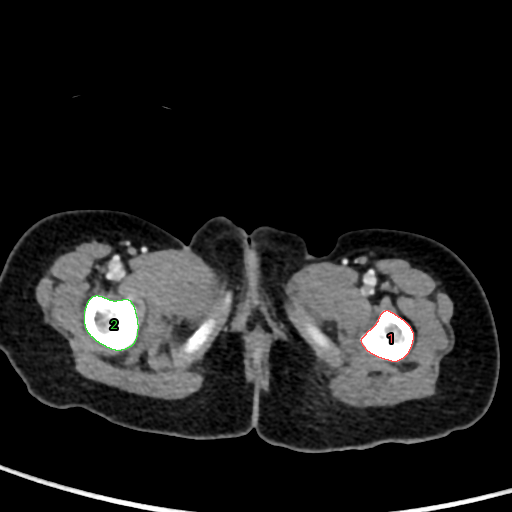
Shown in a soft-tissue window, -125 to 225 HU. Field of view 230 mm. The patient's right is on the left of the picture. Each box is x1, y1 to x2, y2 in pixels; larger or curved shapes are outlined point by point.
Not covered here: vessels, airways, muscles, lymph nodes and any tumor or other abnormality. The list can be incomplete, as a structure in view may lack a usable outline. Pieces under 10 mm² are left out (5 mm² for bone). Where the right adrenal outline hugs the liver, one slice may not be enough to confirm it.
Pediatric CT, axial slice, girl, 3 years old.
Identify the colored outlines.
1: left proximal femur
2: right proximal femur
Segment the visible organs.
| Structure | Location |
|---|---|
| Right proximal femur | x1=84 y1=295 x2=138 y2=350 |
| Left proximal femur | x1=360 y1=310 x2=413 y2=361 |
| Other bones | x1=188 y1=325 x2=208 y2=349 |
| Skin surface | outline [78, 209, 132, 214, 183, 236, 215, 219, 247, 227, 273, 227, 295, 234, 316, 250, 328, 248, 349, 232, 370, 228, 402, 230, 435, 240, 465, 263, 489, 303, 499, 345, 499, 374, 493, 398, 477, 421, 444, 437, 424, 443, 331, 453, 297, 452, 252, 436, 193, 440, 145, 433, 121, 427, 86, 411, 44, 404, 30, 393, 1, 357, 1, 260, 24, 232, 39, 220] |